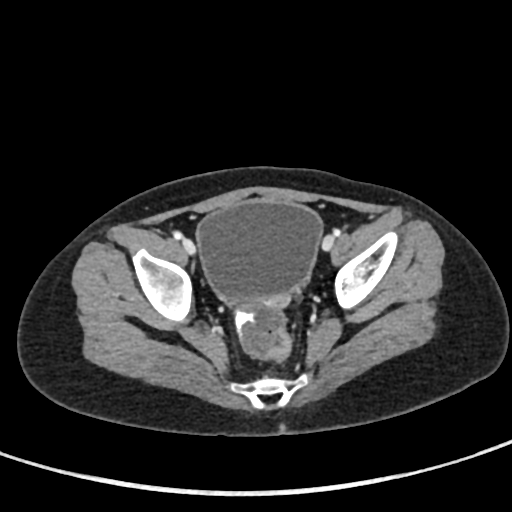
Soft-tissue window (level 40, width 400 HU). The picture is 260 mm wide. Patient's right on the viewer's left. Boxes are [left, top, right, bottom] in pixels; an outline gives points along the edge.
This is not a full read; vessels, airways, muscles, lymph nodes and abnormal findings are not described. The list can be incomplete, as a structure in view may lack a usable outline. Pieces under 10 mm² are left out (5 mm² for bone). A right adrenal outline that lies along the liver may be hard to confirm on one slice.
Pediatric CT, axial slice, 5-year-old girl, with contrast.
Outlined structures:
Urinary bladder at outline 258,199 298,204 317,213 322,221 322,232 316,257 308,278 294,289 260,299 225,299 213,289 206,277 196,229 200,221 213,212; about 26.8 cm² on this slice. Large intestine: outline 243,303 261,303 281,310 284,315 283,323 276,329 276,342 265,352 263,359 246,353 240,343 235,325 234,309 237,305; about 5.4 cm² on this slice. Uterus and cervix: [263, 294, 291, 308]. Rectum at outline 282,325 286,329 291,342 290,354 286,359 281,362 274,360 266,360 266,353 277,344 278,328; about 1.5 cm² on this slice. Skeleton: outline 141,249 144,249 155,258 175,264 187,274 191,284 190,306 182,319 173,320 161,314 144,293 133,262 133,257; outline 303,374 307,376 307,383 297,388 283,405 279,404 283,395 281,391 276,391 273,393 257,393 256,396 263,405 259,408 256,407 246,395 241,396 230,391 228,388 228,385 231,382 239,384 250,382 253,384 265,379 285,379 293,381; outline 389,232 393,232 396,235 396,245 384,274 373,288 356,304 348,308 341,306 335,290 335,279 338,272 349,261. Outer skin contour: outline 245,166 310,168 386,186 421,200 446,218 480,253 510,307 510,350 495,371 455,395 405,415 348,429 268,439 200,437 127,427 72,412 37,391 19,361 17,330 26,298 49,261 89,224 135,194 177,178.